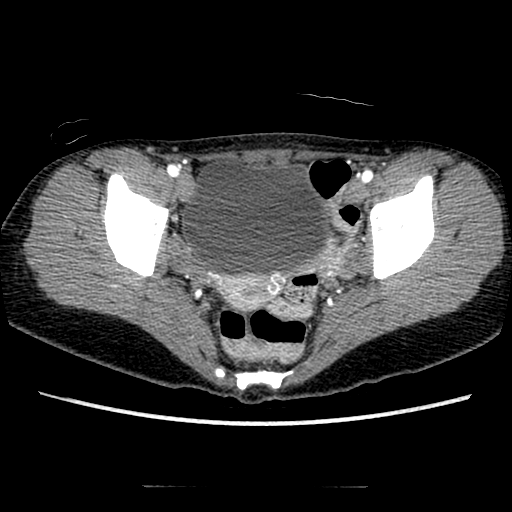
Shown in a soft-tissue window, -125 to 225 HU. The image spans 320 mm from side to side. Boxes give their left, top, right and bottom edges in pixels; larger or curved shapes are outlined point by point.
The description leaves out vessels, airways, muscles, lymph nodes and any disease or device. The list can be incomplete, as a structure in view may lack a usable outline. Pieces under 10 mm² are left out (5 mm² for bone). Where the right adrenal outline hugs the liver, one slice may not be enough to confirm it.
Pediatric CT, axial slice, girl, 15 years old, with intravenous and oral contrast.
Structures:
Large intestine at outline (330, 157) (342, 158) (355, 169) (344, 194) (362, 208) (363, 219) (356, 236) (343, 248) (335, 269) (318, 289) (310, 316) (285, 316) (271, 308) (269, 303) (283, 290) (287, 276) (312, 265) (325, 252) (333, 238) (332, 211) (312, 183) (309, 167) (312, 161). Urinary bladder at outline (219, 160) (232, 160) (256, 168) (306, 167) (309, 181) (327, 208) (331, 226) (329, 240) (313, 262) (292, 271) (275, 271) (267, 275) (245, 271) (238, 277) (229, 277) (209, 270) (195, 258) (183, 234) (182, 215) (202, 169). The rectum is at outline (224, 308) (231, 308) (244, 314) (265, 309) (283, 319) (300, 319) (307, 326) (303, 353) (291, 363) (271, 359) (241, 361) (231, 358) (223, 351) (218, 336) (218, 314). The uterus and cervix are at outline (174, 233) (180, 235) (190, 256) (206, 272) (236, 281) (247, 274) (265, 279) (273, 275) (283, 274) (280, 290) (262, 306) (247, 311) (235, 307) (212, 286) (187, 275) (178, 274) (170, 268) (166, 254) (166, 244) (169, 237). Skeleton at outline (114, 174) (121, 176) (134, 193) (167, 210) (167, 219) (153, 272) (150, 275) (141, 275) (119, 263) (108, 243) (104, 210) (108, 198) (108, 182); left=216, top=369, right=223, bottom=376; outline (246, 372) (274, 372) (285, 375) (277, 387) (273, 387) (264, 382) (256, 382) (250, 383) (245, 387) (240, 388) (237, 384) (237, 375); outline (425, 176) (431, 178) (433, 189) (433, 237) (412, 264) (387, 277) (378, 278) (374, 275) (370, 212) (381, 202) (409, 193). The outer skin contour is at outline (258, 132) (301, 132) (362, 140) (420, 140) (453, 148) (487, 165) (501, 186) (510, 214) (511, 239) (510, 297) (493, 338) (477, 349) (416, 373) (326, 397) (249, 406) (194, 389) (163, 387) (108, 369) (30, 337) (12, 324) (1, 297) (1, 221) (28, 183) (44, 167) (70, 152) (111, 140) (187, 140).